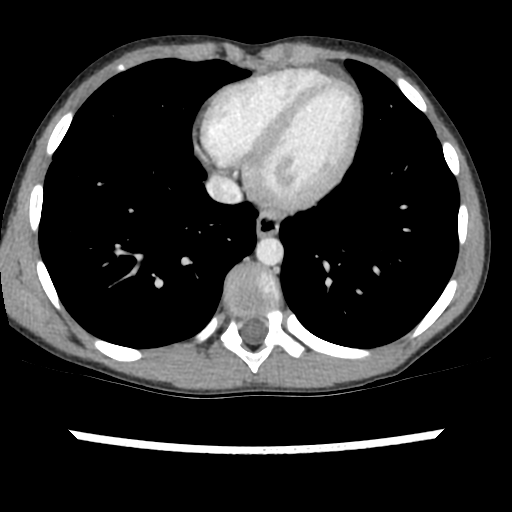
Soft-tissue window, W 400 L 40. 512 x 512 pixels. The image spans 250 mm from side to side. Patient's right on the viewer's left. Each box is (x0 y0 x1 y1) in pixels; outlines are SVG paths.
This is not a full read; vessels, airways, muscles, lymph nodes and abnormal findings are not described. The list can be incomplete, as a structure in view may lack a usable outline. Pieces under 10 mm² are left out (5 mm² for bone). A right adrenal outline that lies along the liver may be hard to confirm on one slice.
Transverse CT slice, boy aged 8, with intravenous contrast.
Outlined structures:
| Label | Position |
|---|---|
| Right lung | outline M168 58L184 62L220 60L248 73L224 83L203 100L193 116L190 133L191 154L205 173L201 183L206 194L218 204H248L256 212L255 244L223 276L215 310L197 332L164 345L131 347L91 333L62 302L40 250L44 183L54 161V153L82 105L111 78L141 64Z with a hole M116 241L129 251H143L146 257L135 278H128L109 288V283L127 273L135 263L131 256L116 259L107 251Z with a hole M183 255L190 256L194 263L181 266L179 259Z with a hole M153 271L164 279V286L159 290L153 286L150 275Z |
| Heart | outline M296 67L323 71L353 87L360 105L359 132L352 157L338 181L312 204L284 217H276L264 213L230 177L209 174L194 147V126L205 102L222 88L269 72Z |
| Vertebral canal | (241 318 267 344) |
| Esophagus | (257 216 278 237) |
| Left lung | outline M348 60L370 66L382 74L427 119L455 179L459 196L457 255L439 296L408 331L392 341L372 347L341 345L314 334L290 308L282 288V264L286 252L280 238L282 223L317 209L341 184L360 145L364 129V96L346 66Z with a hole M315 253L332 267L334 282L327 295L323 284L325 272L321 262L313 256Z |
| Bone | (29 185 42 229); outline M38 262H41L47 271L55 290L59 307H56L53 304L39 280L37 274Z; outline M66 114L71 115L69 125L58 145L51 153H48L47 144L49 137L56 124Z; outline M97 341H102L118 346L131 348L136 350L140 354V357L131 361L116 360L100 351L95 345Z; (198 318 217 339); outline M272 311H278L281 313V329L299 344L303 350L296 357L291 355L281 345L275 344L266 358L258 366L257 370L253 372L245 361L224 344L221 336L233 322L236 325L237 332L241 338L240 346L248 352L253 354L257 353L267 346L264 341L269 330V320L267 315Z; outline M292 314L299 323L314 336L338 346L365 351L368 353L367 355L359 358H340L313 349L288 329L287 319Z; (398 79 426 110); outline M452 280L455 281L456 288L450 302L427 328L415 336L414 332L439 299L447 285Z; (443 143 459 174); (458 205 468 243) |
| Body surface (skin) | outline M168 35H206L248 43L290 36H322L375 48L406 65L426 86L459 134L485 198L489 219L488 269L481 293L463 321L393 376L346 391L311 396L250 393L196 398L174 395L75 365L22 335L10 321L1 302L0 239L1 211L26 150L56 100L87 67L128 43Z |